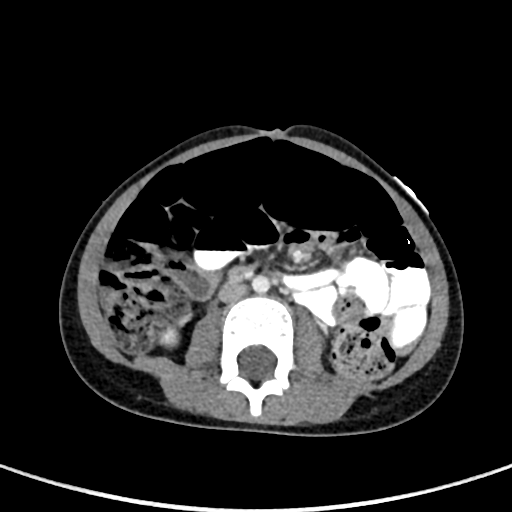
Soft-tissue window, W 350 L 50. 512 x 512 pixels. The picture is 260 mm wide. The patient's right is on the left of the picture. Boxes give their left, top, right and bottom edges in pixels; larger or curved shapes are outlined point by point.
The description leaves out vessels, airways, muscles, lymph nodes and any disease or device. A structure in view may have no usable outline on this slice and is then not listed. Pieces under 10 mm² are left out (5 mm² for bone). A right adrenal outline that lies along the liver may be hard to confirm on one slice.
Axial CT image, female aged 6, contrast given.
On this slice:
[{"structure": "large intestine", "location": ["outline (257, 136) (285, 138) (363, 170) (369, 186) (360, 219) (348, 228) (320, 230) (287, 225) (259, 206) (211, 213) (210, 221) (199, 230) (187, 251) (180, 255) (162, 256) (163, 270) (189, 295) (193, 302) (192, 312) (182, 324) (161, 329) (156, 343) (147, 351) (129, 354) (121, 350) (108, 331) (97, 293) (100, 259) (117, 220) (143, 183) (161, 168) (179, 161) (184, 165) (194, 156)", "outline (344, 294) (359, 297) (365, 310) (379, 318) (395, 348) (395, 363) (384, 377) (375, 380) (348, 379) (332, 366) (330, 352) (337, 328) (332, 306) (335, 300)"]},
{"structure": "right kidney", "location": ["left=159, top=327, right=180, bottom=348"]},
{"structure": "small intestine", "location": ["outline (373, 175) (396, 201) (422, 254) (429, 280) (425, 329) (418, 343) (405, 355) (399, 354) (382, 318) (369, 311) (364, 299) (355, 293) (343, 292) (335, 297) (330, 306) (334, 323) (329, 326) (304, 305) (295, 302) (291, 291) (248, 255) (237, 257) (223, 270) (217, 288) (205, 300) (195, 299) (164, 266) (165, 257) (187, 255) (199, 233) (215, 217) (245, 210) (259, 208) (276, 222) (291, 228) (319, 232) (354, 228) (364, 215)"]},
{"structure": "bones", "location": ["outline (249, 298) (266, 298) (281, 304) (289, 314) (293, 333) (288, 384) (279, 394) (266, 395) (257, 415) (251, 412) (250, 402) (243, 393) (229, 389) (221, 380) (226, 317) (236, 304) with a hole (256, 343) (267, 346) (278, 359) (274, 378) (258, 389) (251, 387) (238, 375) (236, 363) (239, 351)"]},
{"structure": "skin surface", "location": ["outline (225, 126) (240, 126) (265, 134) (295, 126) (328, 130) (360, 149) (411, 190) (422, 203) (449, 252) (463, 305) (463, 337) (457, 364) (443, 391) (422, 412) (393, 427) (347, 436) (293, 436) (209, 429) (152, 419) (124, 410) (99, 396) (77, 374) (61, 338) (59, 297) (66, 265) (80, 234) (103, 201) (132, 175) (185, 140)"]}]